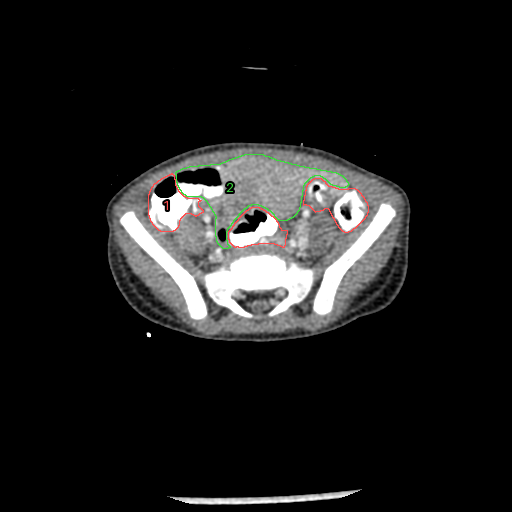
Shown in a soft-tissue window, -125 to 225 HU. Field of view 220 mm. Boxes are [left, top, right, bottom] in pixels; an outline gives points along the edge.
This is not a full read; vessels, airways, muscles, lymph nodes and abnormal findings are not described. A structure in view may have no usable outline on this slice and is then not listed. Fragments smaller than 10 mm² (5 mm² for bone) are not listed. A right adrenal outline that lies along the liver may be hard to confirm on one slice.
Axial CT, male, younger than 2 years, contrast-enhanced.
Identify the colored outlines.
1: large bowel
2: small bowel
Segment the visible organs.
Small bowel: outline 244,154 263,154 300,166 336,172 349,184 339,187 319,175 311,177 303,186 299,210 287,220 277,219 260,205 249,205 227,229 226,239 230,247 222,248 216,241 216,217 211,208 202,197 183,194 177,185 175,172 189,166 219,164. Large bowel at outline 171,173 174,175 175,184 178,190 184,196 201,200 198,202 198,205 203,212 196,216 186,213 180,219 179,225 175,230 160,231 152,224 148,215 148,194 154,183; [228, 207, 287, 247]; outline 314,178 321,178 329,186 339,189 357,189 368,205 368,212 365,218 351,231 344,232 338,227 327,208 315,212 308,205 303,205 306,186. Bone at outline 127,212 133,212 153,239 192,276 206,309 206,314 202,318 197,319 191,316 186,300 174,279 130,235 121,223 121,218; outline 259,255 276,256 285,263 286,269 294,264 301,270 310,270 312,280 304,296 285,310 270,315 276,306 288,296 287,288 283,286 249,290 237,288 230,297 250,314 249,317 240,315 216,302 209,293 205,277 221,269 228,271 230,265 242,257; outline 382,204 389,205 395,214 368,248 346,270 336,288 331,309 323,314 318,313 314,309 314,301 321,286 325,271 340,258 364,232. Body surface (skin): outline 228,142 309,146 344,158 392,182 404,194 409,206 407,271 396,296 382,309 330,331 281,341 206,339 169,329 141,315 124,298 110,269 107,225 110,203 141,174 192,150.